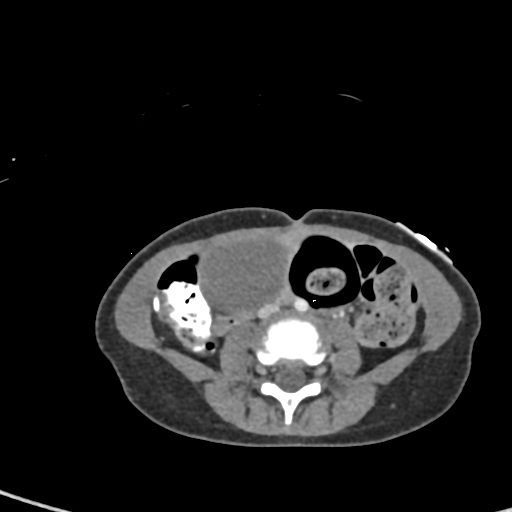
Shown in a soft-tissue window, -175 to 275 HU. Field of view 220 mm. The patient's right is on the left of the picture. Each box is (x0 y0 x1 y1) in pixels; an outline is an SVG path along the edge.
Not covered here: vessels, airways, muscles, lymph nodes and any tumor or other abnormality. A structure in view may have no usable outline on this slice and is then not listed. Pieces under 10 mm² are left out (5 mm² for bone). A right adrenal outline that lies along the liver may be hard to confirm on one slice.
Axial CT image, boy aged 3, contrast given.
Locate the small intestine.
At (274 228 314 256); (276 289 293 306); (352 242 383 278).
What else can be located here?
- Large intestine: outline M194 251L201 254L198 285L212 310L211 332L218 345L210 356L198 355L188 350L171 328L159 321L152 304L154 283L160 270L175 258Z; outline M312 233L329 234L341 240L351 250L362 280L373 272L386 254L409 270L417 285L420 302L415 312L413 331L404 343L396 347L362 345L354 332V325L365 305L359 298L333 313L317 315L303 299L288 292L285 281L290 257L298 241Z
- Urinary bladder: outline M250 239H272L287 247L286 272L281 289L274 300L255 310L217 311L210 305L200 286L204 256L219 244Z
- Bones: (257 319 324 365); outline M266 382L275 384L282 391L288 393L296 392L308 384L317 382L320 385V391L314 395H308L302 398L298 402L291 414L290 423L287 424L285 422V412L281 402L274 396L265 394L261 391L262 384Z
- Skin surface: outline M242 207L268 208L290 214L323 209L362 212L404 225L439 246L471 286L480 314L469 372L450 407L431 422L404 435L377 443L343 447H256L217 443L176 433L144 415L126 395L99 346L96 317L101 300L123 267L161 234L193 218Z